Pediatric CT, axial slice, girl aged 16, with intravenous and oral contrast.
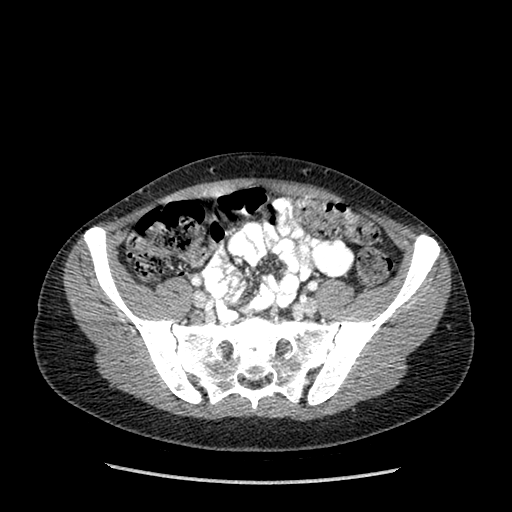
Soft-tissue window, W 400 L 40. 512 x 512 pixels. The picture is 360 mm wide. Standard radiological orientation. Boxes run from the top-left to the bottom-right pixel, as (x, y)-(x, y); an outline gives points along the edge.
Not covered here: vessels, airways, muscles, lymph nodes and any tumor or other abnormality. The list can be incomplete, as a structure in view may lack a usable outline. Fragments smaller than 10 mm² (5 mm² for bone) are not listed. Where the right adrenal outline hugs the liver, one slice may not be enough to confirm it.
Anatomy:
[{"structure": "large bowel", "location": ["outline (182, 198) (199, 200) (208, 207) (206, 240) (210, 255) (196, 269) (170, 275) (153, 285) (144, 284) (134, 277) (126, 261) (128, 234) (147, 210)", "outline (299, 198) (337, 202) (371, 218) (380, 229) (381, 245) (393, 260) (390, 275) (374, 286) (362, 284) (358, 280) (356, 271) (356, 248) (341, 237) (319, 238) (303, 228) (293, 209) (294, 201)"], "area": "area 48.7 cm²"},
{"structure": "small bowel", "location": ["outline (252, 186) (263, 188) (272, 197) (289, 197) (292, 215) (304, 233) (321, 241) (341, 240) (350, 249) (354, 260) (344, 274) (336, 277) (315, 269) (299, 283) (297, 294) (287, 307) (275, 303) (227, 323) (218, 318) (215, 301) (200, 276) (213, 253) (208, 240) (210, 200)"], "area": "area 62.2 cm²"},
{"structure": "bone", "location": ["outline (91, 228) (100, 228) (105, 233) (109, 270) (128, 309) (145, 320) (167, 319) (182, 326) (219, 326) (223, 323) (233, 326) (247, 318) (260, 318) (270, 323) (298, 319) (316, 324) (348, 319) (372, 320) (399, 293) (418, 237) (432, 238) (439, 252) (419, 287) (381, 324) (362, 348) (336, 392) (321, 403) (312, 405) (308, 402) (309, 391) (322, 367) (318, 365) (306, 372) (297, 401) (291, 401) (276, 391) (261, 397) (255, 408) (238, 393) (229, 393) (211, 403) (200, 378) (189, 372) (187, 379) (201, 398) (194, 404) (183, 400) (166, 386) (139, 330) (100, 286) (84, 238) with a hole (280, 338) (287, 339) (292, 349) (283, 358) (275, 359) (272, 356) with a hole (223, 340) (233, 346) (231, 361) (219, 361) (221, 351) (218, 345) with a hole (238, 374) (247, 381) (266, 383) (268, 378) (270, 383) (261, 389) (250, 390) (237, 382)"]},
{"structure": "body surface (skin)", "location": ["outline (232, 152) (288, 154) (335, 168) (416, 216) (445, 243) (467, 292) (474, 345) (463, 381) (443, 404) (399, 427) (335, 447) (297, 452) (213, 451) (163, 443) (123, 431) (81, 411) (51, 388) (36, 362) (33, 329) (42, 283) (64, 243) (89, 220) (152, 180) (190, 162)"]}]